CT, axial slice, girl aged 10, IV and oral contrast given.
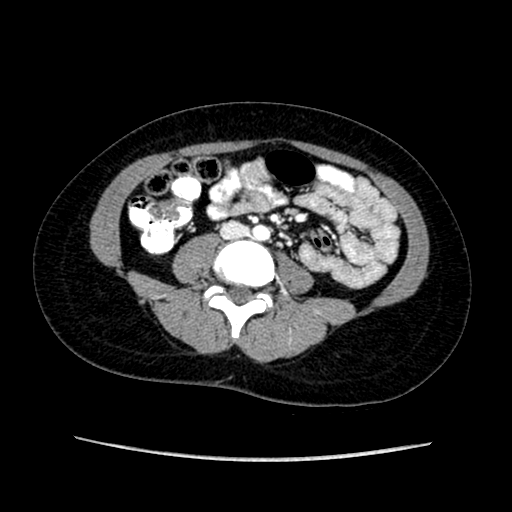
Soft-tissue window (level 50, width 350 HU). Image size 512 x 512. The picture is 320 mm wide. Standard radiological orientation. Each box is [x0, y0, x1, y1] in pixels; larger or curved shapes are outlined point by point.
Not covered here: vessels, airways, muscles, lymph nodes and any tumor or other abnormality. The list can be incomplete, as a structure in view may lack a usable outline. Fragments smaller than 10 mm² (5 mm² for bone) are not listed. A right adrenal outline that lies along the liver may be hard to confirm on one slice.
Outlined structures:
[{"structure": "small intestine", "location": ["outline 255,157 260,157 263,160 269,182 286,197 287,204 279,205 264,212 249,212 228,216 220,220 211,219 207,213 207,207 210,203 209,190 223,178 230,168 237,168", "outline 319,164 333,164 352,176 366,177 396,212 394,222 400,231 397,254 382,277 363,287 353,288 335,280 328,272 311,270 300,259 299,247 303,242 319,254 346,259 339,247 335,223 293,202 295,197 314,186"], "area": "43.7 cm²"},
{"structure": "large intestine", "location": ["outline 198,156 227,158 231,163 221,171 216,180 200,185 201,191 194,200 193,215 174,231 175,240 171,249 161,255 147,252 139,242 140,230 128,217 128,201 142,192 147,179 154,172 168,167 177,159", "outline 275,148 295,150 308,157 315,166 315,176 313,180 305,185 289,186 274,178 266,167 265,157 268,152", "outline 315,227 320,228 331,240 331,248 329,251 323,252 319,250 310,239 309,231 311,228"], "area": "28.2 cm²"},
{"structure": "bones", "location": ["[204, 286, 222, 298]", "outline 260,293 269,296 271,300 271,305 269,306 267,304 266,308 262,312 253,313 243,323 238,336 235,338 232,336 232,326 224,311 209,305 209,301 215,295 222,295 225,296 236,306 242,306 252,300 257,299 257,295", "outline 242,240 259,244 268,252 273,263 274,271 271,280 262,285 247,285 229,280 221,269 219,271 215,269 215,261 220,252 227,245"]},
{"structure": "skin surface", "location": ["outline 246,101 318,108 373,128 400,145 425,169 449,205 469,259 469,312 451,354 434,373 406,395 383,403 355,407 306,408 218,387 134,379 86,362 64,345 47,323 34,288 32,257 42,220 65,186 102,151 143,124 187,108"]}]